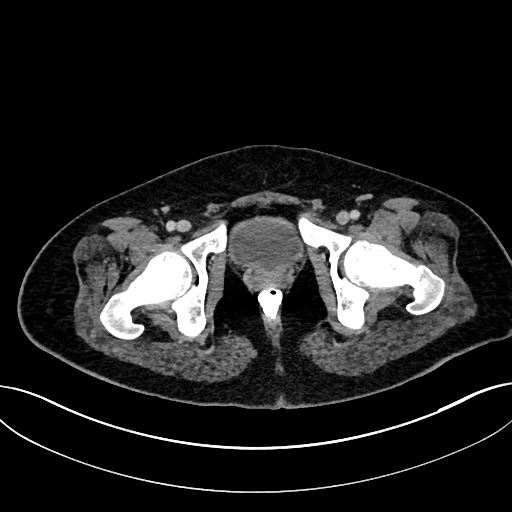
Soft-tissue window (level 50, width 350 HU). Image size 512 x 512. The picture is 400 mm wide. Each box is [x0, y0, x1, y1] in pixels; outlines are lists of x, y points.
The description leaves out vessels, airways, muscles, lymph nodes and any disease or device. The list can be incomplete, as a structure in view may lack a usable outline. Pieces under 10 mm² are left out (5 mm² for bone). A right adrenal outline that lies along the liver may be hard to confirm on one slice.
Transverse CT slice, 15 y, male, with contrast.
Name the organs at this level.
Urinary bladder, rectum, right proximal femur and left proximal femur.
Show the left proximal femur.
Outline 362,241 381,246 396,258 429,269 444,284 439,302 429,311 415,314 406,308 415,300 414,288 410,284 367,287 355,283 346,272 345,259 349,249; 22.0 cm².
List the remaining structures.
Urinary bladder: outline 260,216 283,218 294,227 302,251 297,261 288,269 279,271 254,269 236,263 230,256 229,238 234,226 243,220; 20.5 cm²
Rectum: outline 267,288 275,288 279,290 282,295 281,301 277,308 277,312 273,318 264,313 262,306 258,301 259,293; 3.3 cm²
Right proximal femur: outline 164,252 179,254 186,260 191,273 188,288 178,297 135,305 130,309 129,315 134,324 143,326 142,332 134,338 116,336 103,323 101,319 103,310 112,297 124,292 144,272 153,258; 21.9 cm²
Other bones: outline 222,224 226,230 224,249 220,252 210,251 205,256 204,264 208,278 203,301 205,325 197,335 188,336 179,329 177,314 171,305 193,286 196,287 198,285 199,276 193,262 181,249 189,242 213,231; outline 302,218 351,239 338,256 336,271 340,279 345,278 349,282 352,281 355,286 365,290 368,294 362,308 363,322 360,327 352,328 345,326 338,319 338,300 330,275 330,251 325,245 314,247 304,241 299,228 299,221
Skin surface: outline 259,144 308,148 332,154 430,186 470,207 489,226 511,257 511,336 463,353 392,389 341,403 299,409 191,405 136,393 80,371 45,352 26,336 18,319 20,287 34,258 61,228 100,202 167,172 214,154